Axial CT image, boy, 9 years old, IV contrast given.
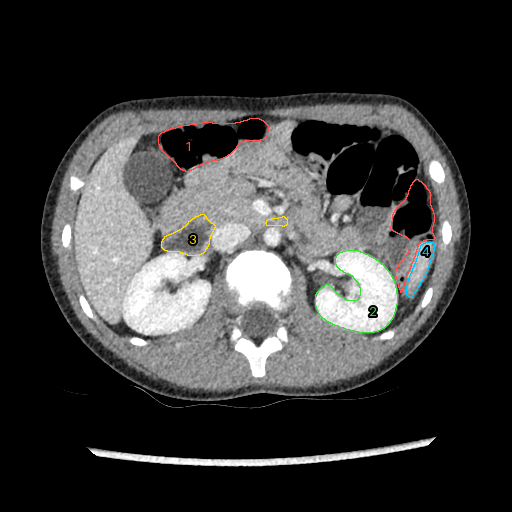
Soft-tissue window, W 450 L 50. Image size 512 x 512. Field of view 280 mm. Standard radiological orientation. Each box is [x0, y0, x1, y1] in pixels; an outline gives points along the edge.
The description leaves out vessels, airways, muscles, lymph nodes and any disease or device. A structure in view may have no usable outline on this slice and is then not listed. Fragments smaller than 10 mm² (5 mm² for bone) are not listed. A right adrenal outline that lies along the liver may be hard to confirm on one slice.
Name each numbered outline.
1: large intestine
2: left kidney
3: duodenum
4: spleen
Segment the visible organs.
- Spinal canal: [240, 306, 277, 337]
- Liver: outline 129,136 137,138 123,160 119,181 125,195 147,222 151,246 125,286 119,320 111,323 96,310 80,280 74,226 92,168 106,150
- Gallbladder: [121, 150, 172, 203]
- Spleen: outline 425,242 434,243 433,254 422,281 413,295 409,297 406,294 407,281 416,260 420,245
- Pancreas: [206, 187, 265, 225]
- Duodenum: [161, 214, 215, 255]; [265, 216, 287, 226]
- Small intestine: outline 288,118 381,126 402,135 415,147 420,157 419,172 390,214 388,229 407,241 407,249 392,273 380,259 360,248 343,248 319,256 298,247 286,236 289,218 284,192 264,180 258,180 251,187 230,187 178,228 164,234 159,232 157,214 160,205 171,191 182,186 188,172 229,157 244,142 264,141 275,122
- Large intestine: outline 249,118 259,118 268,125 267,135 263,139 242,141 227,156 203,163 189,171 180,169 158,144 158,135 170,128 201,122 234,123; outline 415,179 421,181 430,192 430,204 434,213 432,232 435,238 424,240 418,245 402,291 400,292 395,270 408,251 409,240 405,236 393,231 390,226 394,210 405,199 410,185
- Right kidney: outline 163,253 178,253 186,259 179,275 164,282 164,287 170,294 193,280 201,279 210,285 209,296 203,312 190,326 161,334 140,333 131,328 124,319 124,295 138,270
- Left kidney: outline 345,250 358,250 375,258 385,266 394,280 397,293 395,312 390,322 378,331 358,332 339,327 322,318 316,309 315,294 325,284 330,285 347,300 356,300 359,297 358,283 335,264 336,255
- Skeleton: [61, 225, 71, 247]; [70, 176, 83, 190]; [79, 296, 93, 317]; [130, 338, 146, 345]; outline 250,250 263,250 272,253 287,268 291,282 286,295 282,295 280,292 278,294 285,305 280,309 276,309 260,300 250,301 243,305 238,301 239,294 234,289 229,288 226,280 227,267 242,252; outline 281,327 286,331 287,341 281,340 281,349 272,352 266,358 266,363 264,366 265,374 260,377 254,376 252,374 247,358 241,352 235,349 236,341 232,339 234,329 236,328 240,331 241,338 245,338 256,347 259,347 267,338 275,336 277,334 276,333 278,329; [380, 331, 393, 339]; [421, 288, 432, 307]; [429, 161, 444, 183]; [441, 221, 452, 244]
- Outer skin contour: outline 318,92 371,93 400,98 425,117 451,152 465,187 470,233 463,272 444,313 430,333 398,364 373,381 342,393 312,398 257,394 222,401 187,401 138,387 106,364 79,338 60,310 46,277 41,252 42,216 50,184 65,153 92,120 122,102 169,96 266,97